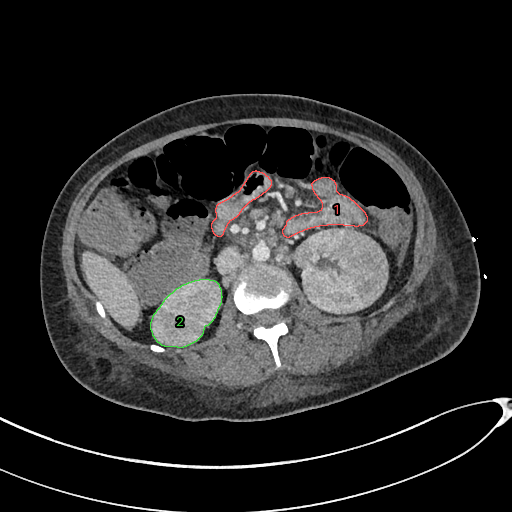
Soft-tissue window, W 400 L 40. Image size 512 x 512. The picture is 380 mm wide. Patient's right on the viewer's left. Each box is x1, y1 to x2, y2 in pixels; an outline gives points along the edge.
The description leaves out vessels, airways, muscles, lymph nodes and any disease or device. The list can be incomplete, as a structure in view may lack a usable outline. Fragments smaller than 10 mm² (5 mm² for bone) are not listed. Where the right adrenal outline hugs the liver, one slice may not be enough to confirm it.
Axial CT, 15-year-old female, contrast given.
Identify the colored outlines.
1: small intestine
2: right kidney
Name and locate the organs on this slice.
[{"structure": "spinal canal", "location": ["outline [264, 308, 272, 308, 278, 312, 279, 319, 277, 323, 271, 327, 261, 326, 256, 320, 257, 312]"]},
{"structure": "liver", "location": ["outline [86, 250, 97, 253, 109, 260, 124, 274, 131, 284, 140, 305, 139, 316, 132, 327, 126, 328, 122, 326, 109, 313, 89, 286, 81, 261, 82, 254]"], "area": "14.0 cm²"},
{"structure": "small intestine", "location": ["outline [255, 170, 268, 176, 271, 180, 270, 187, 261, 195, 250, 201, 236, 217, 230, 220, 221, 236, 215, 235, 212, 231, 211, 223, 216, 217, 216, 205, 237, 192, 249, 174]", "outline [321, 177, 329, 177, 334, 180, 336, 190, 353, 200, 365, 212, 367, 221, 363, 225, 358, 226, 342, 224, 320, 225, 305, 229, 289, 237, 284, 236, 282, 229, 288, 219, 301, 213, 316, 212, 321, 209, 322, 203, 314, 193, 311, 185, 314, 180]"], "area": "21.1 cm²"},
{"structure": "large intestine", "location": ["outline [237, 123, 297, 126, 342, 138, 375, 154, 398, 173, 409, 190, 413, 212, 407, 233, 397, 252, 392, 254, 379, 236, 377, 219, 345, 192, 333, 170, 319, 171, 304, 180, 289, 180, 251, 165, 239, 188, 211, 205, 203, 234, 210, 247, 207, 274, 177, 285, 155, 307, 144, 309, 129, 276, 108, 256, 78, 239, 76, 229, 80, 216, 111, 176, 126, 173, 129, 161, 135, 156, 153, 154, 164, 143, 199, 131, 220, 135, 228, 126]"], "area": "148.3 cm²"},
{"structure": "right kidney", "location": ["outline [199, 279, 214, 280, 219, 284, 222, 297, 215, 317, 204, 327, 202, 335, 196, 341, 183, 347, 161, 345, 156, 341, 150, 329, 153, 314, 176, 288]"], "area": "19.1 cm²"},
{"structure": "left kidney", "location": ["outline [331, 228, 352, 229, 368, 236, 379, 246, 388, 264, 387, 281, 380, 297, 370, 306, 353, 313, 333, 314, 314, 306, 302, 289, 303, 270, 292, 259, 295, 250, 308, 236]"], "area": "35.3 cm²"},
{"structure": "bones", "location": ["x1=97 y1=302 x2=104 y2=316", "x1=151 y1=345 x2=163 y2=351", "outline [242, 282, 245, 283, 245, 287, 243, 290, 247, 295, 252, 294, 257, 298, 260, 296, 272, 298, 275, 297, 281, 291, 283, 291, 287, 295, 287, 298, 281, 305, 276, 308, 262, 308, 253, 313, 246, 314, 237, 307, 234, 301, 235, 291]", "outline [279, 323, 284, 323, 287, 327, 287, 331, 284, 334, 280, 335, 277, 339, 276, 346, 280, 362, 278, 366, 275, 362, 272, 350, 268, 343, 264, 339, 256, 337, 253, 331, 257, 327, 271, 328]"]},
{"structure": "skin surface", "location": ["outline [227, 94, 285, 94, 349, 110, 394, 132, 430, 163, 461, 211, 473, 239, 481, 277, 475, 315, 456, 347, 424, 367, 359, 395, 262, 421, 186, 421, 134, 409, 95, 394, 70, 374, 50, 339, 40, 290, 42, 245, 58, 196, 83, 162, 125, 130, 174, 106]"]}]